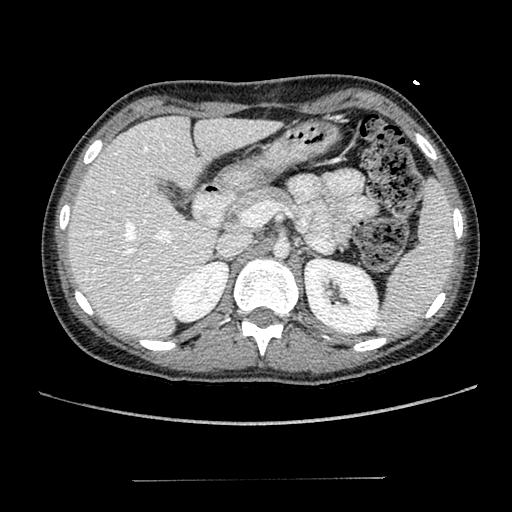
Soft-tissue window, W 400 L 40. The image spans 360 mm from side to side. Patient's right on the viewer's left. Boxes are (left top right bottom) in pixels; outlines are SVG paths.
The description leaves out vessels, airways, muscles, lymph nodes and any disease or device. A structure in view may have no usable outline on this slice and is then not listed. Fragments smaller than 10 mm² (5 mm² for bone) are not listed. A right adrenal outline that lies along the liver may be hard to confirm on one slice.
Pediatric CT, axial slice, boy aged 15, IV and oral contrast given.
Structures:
Liver at outline M166 116H184L189 120L190 141L196 154L199 152L194 132L200 120L235 118L282 124L259 139L212 158L187 188L169 177L155 180L159 195L175 211L214 230L217 238L211 255L189 269L171 292L173 330L164 336L144 338L114 330L83 293L70 260L69 223L80 185L106 147L128 129Z; 119.0 cm². Right kidney: (172 262 228 322); 11.9 cm². Duodenum at (191 182 235 227); 6.6 cm². The stomach is at outline M311 119L327 120L337 124L342 132L341 137L319 153L296 163L247 191L230 190L214 179L223 169L267 150L284 133Z; 19.3 cm². The pancreas is at outline M263 187H275L285 190L289 194L294 207L288 206L280 200L272 197H263L255 200L232 221L227 222L225 220V214L238 198Z; 4.4 cm². Spinal canal: (250 306 276 327). The small intestine is at outline M341 168L355 170L363 176V194L377 204L378 211L350 223L341 246L333 253L323 254L311 248L301 237L296 224L297 204L286 180L299 173L319 176Z; 25.4 cm². Left kidney at outline M316 258L351 264L368 274L377 296V314L370 329L358 333H342L325 324L313 313L306 291L304 267L310 260Z; 21.8 cm². Large intestine at outline M369 112L379 114L400 127L423 183L417 206L407 221L408 241L397 260L381 273L374 272L363 262L352 234V228L358 222L391 214L367 194V173L360 165V150L365 142L359 136L358 122Z; 35.2 cm². The spleen is at outline M430 176L442 187L451 210L454 235L451 269L442 288L417 322L396 333L379 334L376 325L388 277L401 259L419 243L423 192Z; 30.8 cm². Bones at (59 205 70 228); outline M77 291L82 294L90 305L92 310L90 314L86 312L77 302L75 297Z; outline M97 140L101 142V148L97 155L91 161L86 163L84 161L85 153L89 147Z; (140 339 174 350); outline M256 259H272L288 268L292 274L298 289L297 299L286 314L281 315L264 305L246 312L239 310L240 307L234 297L236 281L246 269L248 263Z; outline M245 321L253 323L259 328H266L270 325L280 324L282 326L281 336L278 338L273 336L271 337L267 342L263 354H261L255 338L251 335L244 336L242 334L241 327L242 323Z; outline M382 337L385 338V342L373 349L359 351L354 348V346L360 342Z; outline M417 134L424 138L432 147L436 155L435 159L428 156L418 144L416 138Z; outline M441 293L444 294L445 299L438 309L429 317H427L426 313L429 307L437 296Z; (453 209 462 237). Skin surface at outline M310 74L360 76L394 89L431 125L461 170L477 215L479 261L471 295L452 331L434 349L416 359L358 379L323 385L253 382L214 385L171 381L120 369L85 353L58 320L42 271V228L48 200L66 159L85 132L115 101L147 84L170 80L253 82Z.